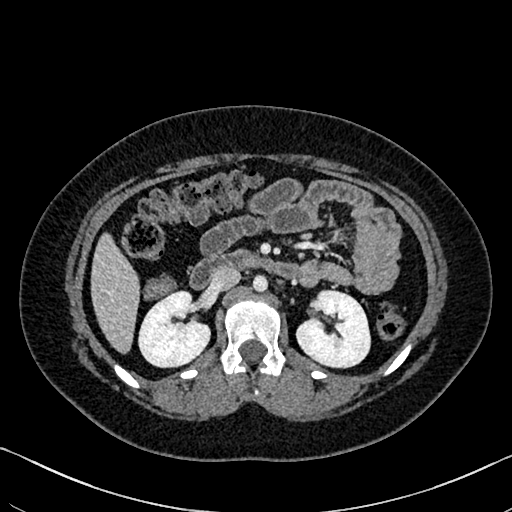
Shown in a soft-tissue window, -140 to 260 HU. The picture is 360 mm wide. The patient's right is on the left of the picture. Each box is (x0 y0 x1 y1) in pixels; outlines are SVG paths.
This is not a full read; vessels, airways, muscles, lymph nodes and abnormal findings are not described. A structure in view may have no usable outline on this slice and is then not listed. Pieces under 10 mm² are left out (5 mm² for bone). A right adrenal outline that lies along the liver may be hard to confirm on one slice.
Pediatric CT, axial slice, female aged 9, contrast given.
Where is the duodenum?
Outline M240 249H245L262 258L297 264L299 266L297 275L289 279L263 268H246L239 270L223 265L215 271L211 280L205 287L202 289H193L190 287V274L199 262Z.
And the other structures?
- Spinal canal: (239 340 266 363)
- Liver: outline M104 232L112 236L139 279L135 326L131 347L127 353L119 352L107 340L92 301V262L99 238Z
- Small intestine: outline M287 177L301 185L315 180L351 184L366 191L376 206L393 211L402 234L399 268L391 288L369 295L353 285L330 280H322L313 287L300 283L302 264L311 259L331 262L352 276L355 274L353 256L357 223L351 214L353 207L342 201L327 199L319 204L318 217L325 224L320 228L296 232L264 229L258 235H244L215 255L207 257L202 253L200 238L203 234L229 218L252 216L254 213L247 207L249 199Z
- Large intestine: outline M232 170L258 171L265 182L249 189L244 195L241 209H233L225 214L213 211L207 221L196 225L183 219L173 224L162 223L164 250L157 259L130 257L124 251L121 244L124 225L136 214L137 202L152 189L158 188L168 193L183 182L197 181L217 172Z; (142 272 176 301); (375 301 406 339)
- Right kidney: outline M181 291L190 294L191 302L186 310L173 315L170 321L173 324L202 322L209 327V340L204 349L191 361L178 366H158L150 363L140 351L138 343L140 327L154 305L170 294Z
- Left kidney: outline M324 290L341 292L350 296L359 303L365 313L370 334L369 351L361 361L350 367L334 368L322 365L307 354L298 342L296 336L298 326L312 318H317L323 323V331L327 335L334 333L338 338L341 337L334 325L342 323L345 320L344 316L340 311L324 313L316 298Z
- Bones: outline M117 365L126 371L137 382V387L131 386L117 374L115 370V366Z; (181 369 197 378); outline M250 300L263 302L273 308L279 316L277 346L284 357V361L278 375L268 374L260 370L267 366L263 359L268 349L254 330L251 332L253 336L243 341L237 349L241 357L238 365L245 370L236 373H226L224 370L221 357L228 346L229 340L225 324L227 312L235 304Z; (311 371 326 378); outline M407 346H409L410 349L405 359L394 370L389 373H386V370Z
- Skin surface: outline M244 105L279 106L327 114L388 138L424 163L449 187L469 213L485 245L491 273V309L477 349L446 389L420 415L400 430L370 445L302 461H194L145 451L105 431L61 395L38 367L26 342L19 303L22 264L42 214L61 189L99 154L144 126L185 112Z